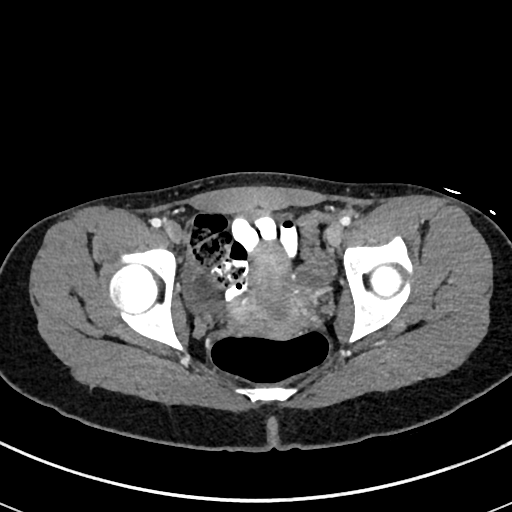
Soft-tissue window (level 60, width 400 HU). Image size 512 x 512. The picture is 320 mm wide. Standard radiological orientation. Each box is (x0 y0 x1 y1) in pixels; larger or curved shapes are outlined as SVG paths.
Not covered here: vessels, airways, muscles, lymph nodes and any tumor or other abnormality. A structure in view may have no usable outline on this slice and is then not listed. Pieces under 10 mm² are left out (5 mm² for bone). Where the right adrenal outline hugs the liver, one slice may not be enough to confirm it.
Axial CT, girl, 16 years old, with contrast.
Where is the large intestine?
At (297 210 331 260).
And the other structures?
Right femoral head: (108 263 158 314)
Gonads (ovaries): (182 274 223 315); (295 260 336 285)
Small intestine: outline M199 212L219 213L250 222L276 212H293L297 214V254L294 259H290L277 238L259 240L247 256V292L236 301L226 303L220 286L195 262L187 248L190 222Z
Rectum: outline M308 331H317L328 338L329 356L321 366L287 385L257 387L222 373L213 366L210 347L219 338L262 336L282 340Z
Urinary bladder: (236 209 270 221)
Uterus and cervix: outline M272 239H276L283 246L289 259L291 293L299 310L296 330L284 338H273L262 334L251 285L249 255L259 242Z
Left femoral head: (369 263 404 298)
Other bones: outline M159 248L170 252L175 259L170 313L174 332L181 349L142 335L133 329L121 315L123 313L142 314L155 305L159 296L158 283L152 272L141 263L127 264L122 257L126 254Z; (237 388 294 401); outline M397 236L405 245L412 267L411 271L397 262L395 264L381 263L369 274L368 286L376 296L387 299L408 284L407 299L386 324L350 341L355 309L344 266L345 251L357 246H381Z
Skin surface: outline M233 172H281L338 182L414 184L450 194L487 215L511 240L510 379L449 415L411 431L339 447L259 453L179 449L106 433L29 400L1 380V259L30 227L52 214L98 198L156 190Z